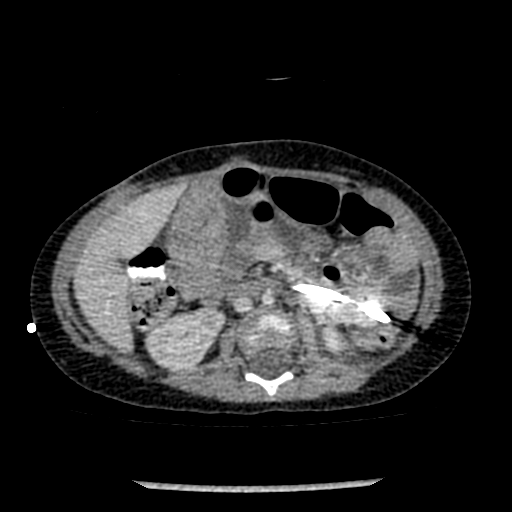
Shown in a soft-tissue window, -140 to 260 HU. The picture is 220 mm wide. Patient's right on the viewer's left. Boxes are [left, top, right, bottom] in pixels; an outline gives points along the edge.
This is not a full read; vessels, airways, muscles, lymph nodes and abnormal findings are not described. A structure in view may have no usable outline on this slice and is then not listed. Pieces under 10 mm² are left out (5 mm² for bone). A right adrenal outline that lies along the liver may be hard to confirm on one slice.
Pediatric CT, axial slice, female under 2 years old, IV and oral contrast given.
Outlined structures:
[{"structure": "vertebral canal", "location": ["[250, 347, 287, 380]"]},
{"structure": "liver", "location": ["outline 181,182 186,184 185,189 157,233 144,248 124,262 129,283 126,303 133,349 121,353 94,330 78,305 73,283 78,258 97,228 121,206 139,196"], "area": "area 15.1 cm²"},
{"structure": "duodenum", "location": ["outline 261,277 278,277 285,280 289,284 289,286 287,289 264,288 256,293 238,295 229,298 225,297 226,290 232,284 243,280"], "area": "area 1.5 cm²"},
{"structure": "small bowel", "location": ["outline 236,165 331,182 369,196 394,215 417,252 421,278 419,301 401,334 386,327 358,328 318,323 290,296 291,283 284,273 263,261 255,263 243,277 215,295 183,300 170,252 162,237 164,229 172,222 186,234 202,225 221,199 222,171"], "area": "area 50.4 cm²"},
{"structure": "large bowel", "location": ["outline 154,240 161,242 167,250 179,289 180,300 172,314 146,332 137,329 132,324 128,305 131,281 126,272 126,261 140,253", "[175, 173, 219, 232]", "[349, 329, 395, 351]"], "area": "area 11.3 cm²"},
{"structure": "right kidney", "location": ["outline 205,308 219,310 225,320 201,361 193,367 174,371 167,370 156,363 146,350 144,344 146,336 157,326 173,317"], "area": "area 6.3 cm²"},
{"structure": "left kidney", "location": ["[321, 327, 353, 357]"], "area": "area 1.3 cm²"},
{"structure": "bone", "location": ["[246, 372, 292, 395]", "[261, 316, 289, 330]"]},
{"structure": "body surface (skin)", "location": ["outline 272,139 316,142 368,160 406,182 444,219 461,247 470,279 467,321 446,360 413,388 376,405 344,411 245,416 137,407 90,391 67,376 38,340 30,315 34,265 55,229 97,194 162,158 202,146"]}]